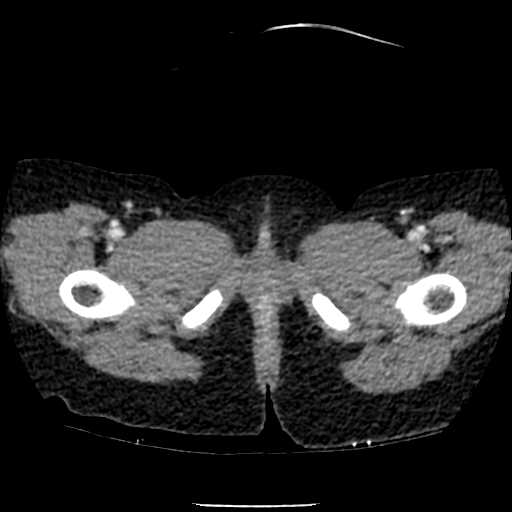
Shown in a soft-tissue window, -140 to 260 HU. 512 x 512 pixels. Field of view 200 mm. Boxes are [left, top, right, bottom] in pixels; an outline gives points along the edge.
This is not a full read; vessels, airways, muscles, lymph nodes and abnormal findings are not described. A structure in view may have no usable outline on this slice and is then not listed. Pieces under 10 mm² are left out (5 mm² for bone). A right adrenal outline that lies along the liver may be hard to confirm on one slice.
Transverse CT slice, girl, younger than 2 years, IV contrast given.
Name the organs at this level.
Right proximal femur and left proximal femur.
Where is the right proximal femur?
Outline 78,270 92,270 114,281 130,294 134,303 123,312 108,317 93,318 73,312 62,300 59,286 69,274.
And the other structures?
- Left proximal femur: outline 435,274 449,274 463,285 466,293 464,305 453,317 439,323 419,324 407,321 395,304 396,300 408,284 416,283
- Other bones: outline 213,290 217,290 222,297 219,305 205,321 193,328 187,327 183,323 182,318; outline 317,293 326,297 347,318 349,325 346,329 337,330 329,326 324,321 312,304 312,298
- Skin surface: outline 41,158 144,174 188,193 204,192 248,175 291,175 308,180 340,199 350,199 378,184 400,178 461,169 484,170 496,179 510,204 507,209 511,239 507,299 510,308 485,367 463,404 440,429 415,439 338,451 315,451 300,446 274,427 242,437 203,437 139,429 82,415 46,394 36,384 1,307 4,302 0,272 4,213 1,204 20,167